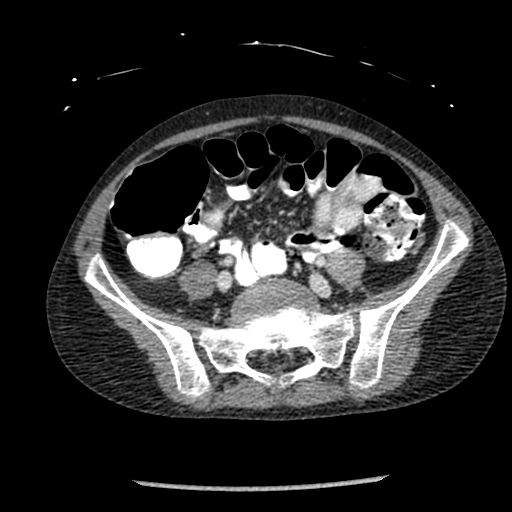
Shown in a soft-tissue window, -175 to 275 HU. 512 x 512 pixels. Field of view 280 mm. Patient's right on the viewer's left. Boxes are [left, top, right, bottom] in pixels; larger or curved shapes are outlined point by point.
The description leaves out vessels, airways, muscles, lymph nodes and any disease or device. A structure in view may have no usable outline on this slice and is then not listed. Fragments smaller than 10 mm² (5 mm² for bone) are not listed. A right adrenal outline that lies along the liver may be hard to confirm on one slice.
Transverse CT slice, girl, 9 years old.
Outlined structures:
The small bowel is at outline 276,123 307,134 318,150 328,138 338,136 357,144 364,154 385,153 410,176 415,192 402,195 379,189 369,194 361,204 358,226 347,232 336,248 317,255 310,263 286,241 291,232 312,223 314,201 305,188 292,196 279,187 281,165 253,196 230,205 219,232 211,239 200,242 184,232 183,227 198,206 208,211 229,198 222,178 202,148 202,141 209,137 235,139 249,130 262,131; outline 230,237 239,238 248,253 257,240 265,238 271,241 285,252 287,263 285,272 282,274 263,276 248,286 241,285 234,273 236,264 235,256 231,252 220,255 217,251 218,241. Large bowel at outline 186,143 201,149 209,163 211,178 199,203 177,231 182,254 173,272 159,278 147,277 133,267 126,255 108,216 110,201 123,177 133,167; outline 380,191 401,197 415,196 426,207 425,218 417,238 401,258 392,261 372,259 362,249 363,206 370,196. Bone at outline 97,254 115,284 136,307 157,320 179,326 191,336 194,351 203,366 209,383 208,390 202,396 183,393 178,388 167,350 158,336 139,318 85,279 89,267 88,262; outline 289,307 303,309 310,318 313,312 336,315 355,310 352,312 355,318 353,336 347,340 342,360 336,367 322,366 313,375 297,379 287,387 282,381 283,375 313,362 315,355 305,346 289,347 283,359 275,357 271,348 250,350 245,355 246,364 273,379 269,385 264,385 240,371 220,371 200,344 203,328 242,328 254,318 273,316 278,310; outline 447,220 452,221 463,232 468,239 467,245 442,266 396,314 385,345 380,376 367,387 356,387 351,382 350,373 360,339 360,312 393,301 417,281 432,258 444,222. Body surface (skin) at outline 262,94 323,98 352,108 391,128 425,153 455,182 488,226 505,266 509,285 507,302 499,329 486,355 464,380 451,389 405,407 324,418 283,421 176,418 137,411 102,397 81,383 60,359 48,327 48,283 70,226 97,180 131,143 171,116 214,100.